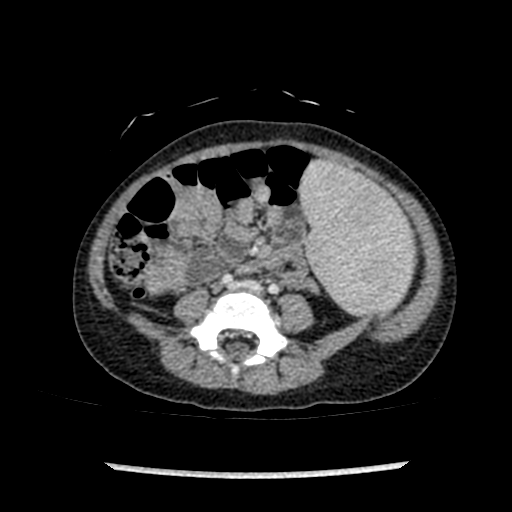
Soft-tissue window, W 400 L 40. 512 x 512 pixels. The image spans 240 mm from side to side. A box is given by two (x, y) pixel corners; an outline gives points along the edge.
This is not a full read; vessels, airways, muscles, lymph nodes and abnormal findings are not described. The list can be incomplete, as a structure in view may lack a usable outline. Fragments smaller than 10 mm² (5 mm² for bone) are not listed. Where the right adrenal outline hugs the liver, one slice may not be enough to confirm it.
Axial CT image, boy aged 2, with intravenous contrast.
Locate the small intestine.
Outline (278, 144) (297, 146) (311, 156) (301, 172) (297, 189) (297, 201) (307, 227) (303, 240) (279, 248) (260, 272) (241, 273) (230, 269) (206, 283) (190, 284) (151, 296) (146, 279) (156, 262) (157, 251) (143, 221) (124, 207) (132, 194) (154, 176) (178, 164).
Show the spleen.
Outline (315, 159) (343, 165) (375, 182) (395, 200) (409, 222) (415, 243) (413, 272) (403, 297) (385, 313) (356, 315) (347, 311) (330, 295) (310, 265) (306, 239) (311, 225) (302, 209) (299, 192) (304, 171).
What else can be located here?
Large intestine: outline (125, 211) (133, 214) (141, 222) (144, 234) (154, 251) (154, 261) (143, 280) (146, 294) (141, 299) (134, 299) (130, 296) (128, 290) (110, 269) (108, 262) (112, 230) (120, 214); outline (292, 245) (298, 246) (302, 250) (309, 271) (319, 286) (319, 295) (307, 290) (287, 289) (280, 284) (280, 275) (271, 267) (270, 263) (278, 254)
Bones: outline (231, 294) (247, 294) (263, 303) (268, 310) (275, 330) (287, 341) (284, 347) (271, 356) (265, 355) (261, 363) (248, 364) (245, 362) (257, 353) (260, 339) (253, 331) (226, 327) (220, 330) (216, 336) (217, 346) (215, 349) (206, 350) (200, 347) (198, 339) (191, 333) (194, 327) (203, 323) (221, 298)
Skin surface: outline (238, 119) (306, 122) (336, 130) (392, 161) (418, 185) (435, 208) (453, 249) (457, 277) (455, 308) (439, 351) (426, 369) (403, 389) (359, 404) (320, 405) (291, 411) (217, 411) (142, 393) (108, 373) (86, 349) (74, 319) (72, 281) (76, 255) (92, 219) (108, 197) (166, 145) (202, 126)